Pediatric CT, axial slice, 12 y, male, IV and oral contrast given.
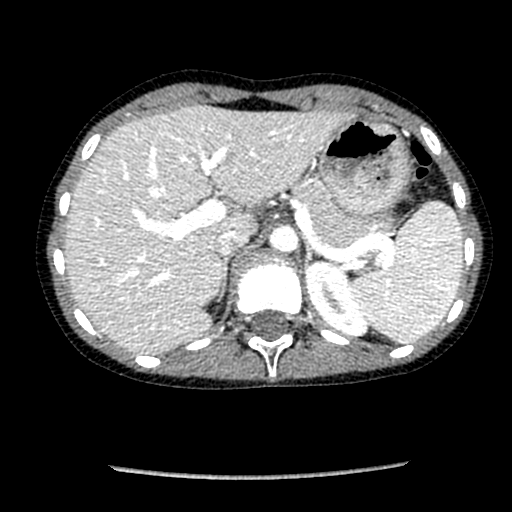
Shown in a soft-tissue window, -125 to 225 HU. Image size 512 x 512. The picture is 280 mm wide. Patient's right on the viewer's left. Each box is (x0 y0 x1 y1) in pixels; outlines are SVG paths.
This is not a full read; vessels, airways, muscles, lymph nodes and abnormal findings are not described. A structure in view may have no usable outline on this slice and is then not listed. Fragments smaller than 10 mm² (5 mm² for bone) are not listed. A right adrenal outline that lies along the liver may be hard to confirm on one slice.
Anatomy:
- Vertebral canal: (251 311 287 340)
- Liver: outline M190 105L244 112L337 111L357 115L325 139L300 178L275 195L246 207L258 226L245 243L220 259L218 290L203 305L211 320L209 329L198 338L169 351L137 353L103 334L74 297L65 249L70 207L80 178L98 147L110 134L136 120Z; area 124.8 cm²
- Spleen: outline M431 201L447 204L457 217L462 239L459 282L442 320L421 338L400 342L377 330L367 320L350 284L361 276L387 270L394 264L398 232L420 207Z; area 29.5 cm²
- Stomach: outline M355 120H374L395 128L410 159L409 182L403 195L392 207L374 216L353 215L340 207L328 191L320 171V158L330 138L342 126Z; area 20.8 cm²
- Pancreas: outline M306 178L317 179L338 209L348 216L365 220L390 212L393 217L391 228L387 231L367 234L344 247L330 245L316 234L308 209L291 191L295 184Z; area 9.1 cm²
- Large bowel: outline M410 131H412L422 142L430 153L433 160V165L430 169L429 175L420 181H413L412 179L416 165L412 157L408 143V133Z; area 2.3 cm²
- Right adrenal: (217 257 227 301)
- Left adrenal: (303 236 313 267)
- Left kidney: outline M318 261L333 264L345 273L353 300L367 325V329L362 335H348L334 329L323 319L312 303L306 285V271L311 264Z; area 8.6 cm²
- Bone: (53 249 64 273); (59 192 70 214); (74 309 95 334); (82 134 99 159); (136 355 159 367); (187 338 210 350); outline M282 261L297 276L301 292L299 310L295 313L271 308L261 309L252 313H245L240 310L237 303L240 299L238 284L243 277L241 275L259 265L263 266L270 263L280 266Z; outline M284 334H289L292 337V342L279 352L275 366L276 373L274 376H271L269 374L268 365L266 363L264 355L259 350L251 347L248 342L250 338L254 336H257L267 342H272L280 338Z; (321 329 348 344); (390 345 413 357); (421 127 440 154); (447 299 462 322); (453 183 465 207); (464 238 474 264)
- Body surface (skin): outline M184 69L214 70L248 78L310 73L354 76L401 95L436 124L477 185L487 210L493 240L491 268L479 306L466 330L444 353L414 371L360 383L182 389L143 383L108 371L88 360L70 343L48 307L36 268V234L48 186L76 135L104 105L145 80Z